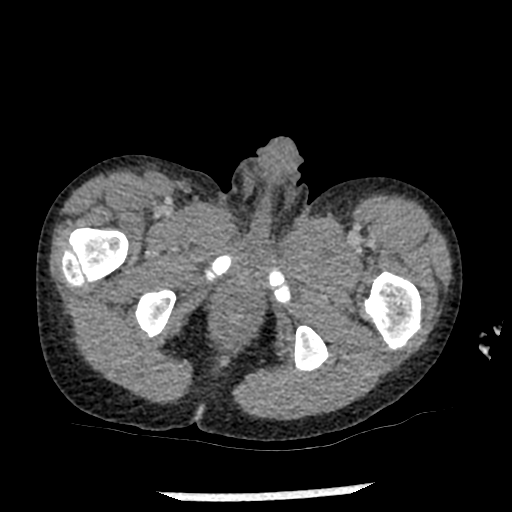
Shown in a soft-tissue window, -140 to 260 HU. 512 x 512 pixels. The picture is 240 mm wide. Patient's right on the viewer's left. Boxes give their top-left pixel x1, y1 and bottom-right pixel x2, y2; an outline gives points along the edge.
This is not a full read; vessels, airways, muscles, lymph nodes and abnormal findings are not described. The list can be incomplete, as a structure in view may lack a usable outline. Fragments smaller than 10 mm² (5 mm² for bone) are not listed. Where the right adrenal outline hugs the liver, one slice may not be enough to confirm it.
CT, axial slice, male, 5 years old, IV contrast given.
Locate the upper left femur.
Outline [384, 273, 410, 283, 419, 296, 419, 325, 406, 341, 395, 347, 390, 345, 384, 338, 366, 306, 374, 281].
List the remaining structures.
- Upper right femur: outline [78, 229, 119, 232, 126, 240, 127, 250, 123, 261, 113, 270, 91, 281, 83, 272, 83, 283, 75, 285, 66, 278, 63, 258, 66, 251, 75, 257, 77, 256, 70, 243, 70, 237]
- Rectum: x1=217 y1=301 x2=251 y2=342
- Gonad: x1=242 y1=167 x2=254 y2=184
- Remaining bones: x1=135 y1=289 x2=175 y2=337; x1=207 y1=271 x2=214 y2=279; x1=212 y1=255 x2=230 y2=275; x1=269 y1=270 x2=289 y2=302; x1=294 y1=325 x2=328 y2=370
- Body surface (skin): outline [277, 139, 286, 140, 294, 146, 302, 177, 313, 190, 323, 190, 358, 178, 392, 178, 420, 189, 442, 209, 457, 239, 462, 285, 451, 332, 432, 366, 403, 396, 369, 419, 338, 432, 298, 441, 245, 441, 189, 428, 165, 431, 139, 429, 105, 421, 79, 409, 63, 394, 48, 370, 37, 322, 38, 244, 46, 216, 58, 195, 92, 166, 125, 155, 152, 156, 219, 181, 226, 180, 248, 157]